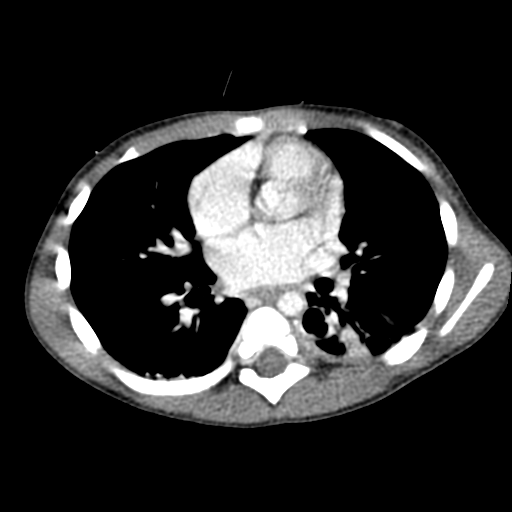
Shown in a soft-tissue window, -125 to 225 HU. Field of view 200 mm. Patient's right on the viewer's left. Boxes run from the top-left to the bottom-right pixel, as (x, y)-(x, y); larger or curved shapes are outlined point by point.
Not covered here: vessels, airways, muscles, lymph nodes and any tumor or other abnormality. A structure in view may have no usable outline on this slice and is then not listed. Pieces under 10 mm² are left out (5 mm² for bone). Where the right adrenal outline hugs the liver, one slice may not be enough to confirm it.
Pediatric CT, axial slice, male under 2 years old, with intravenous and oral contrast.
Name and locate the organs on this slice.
Spinal canal: (256, 348)-(285, 376). Right lung at outline (217, 136) (232, 136) (242, 141) (191, 177) (185, 192) (185, 207) (193, 226) (192, 236) (189, 239) (185, 237) (172, 224) (167, 228) (167, 235) (173, 242) (170, 245) (156, 236) (153, 244) (137, 250) (137, 256) (142, 260) (151, 254) (179, 259) (190, 256) (197, 247) (203, 263) (214, 276) (214, 280) (206, 284) (214, 305) (220, 306) (234, 298) (243, 304) (245, 314) (225, 356) (210, 371) (188, 375) (183, 371) (175, 375) (159, 371) (153, 373) (147, 369) (135, 371) (103, 345) (74, 298) (70, 261) (72, 228) (96, 186) (117, 166) (168, 144) with a hole (186, 279) (200, 287) (186, 297) (189, 305) (198, 305) (202, 309) (200, 329) (195, 336) (192, 329) (181, 329) (171, 334) (169, 330) (177, 323) (177, 306) (163, 308) (157, 301) (168, 291) (181, 292) (181, 284). The left lung is at (303, 309)-(326, 335); outline (326, 128) (357, 132) (396, 154) (423, 177) (439, 209) (447, 254) (431, 303) (420, 320) (379, 353) (370, 349) (367, 343) (369, 335) (359, 322) (355, 319) (348, 321) (342, 316) (348, 310) (348, 291) (355, 265) (352, 263) (344, 268) (340, 265) (341, 259) (350, 253) (340, 238) (346, 212) (344, 180) (331, 158) (308, 135) (312, 130); (315, 278)-(336, 307); (319, 338)-(342, 353). Heart at outline (281, 136) (298, 138) (314, 145) (339, 175) (344, 211) (337, 238) (347, 253) (340, 255) (336, 264) (305, 281) (227, 291) (204, 257) (204, 240) (198, 236) (189, 203) (190, 185) (194, 177) (247, 142) (267, 143). Esophagus at (256, 288)-(278, 304). Bones: (55, 247)-(70, 289); (63, 186)-(89, 223); outline (71, 307) (84, 318) (95, 334) (99, 342) (99, 347) (95, 353) (92, 353) (86, 349) (75, 332) (70, 318) (69, 309); outline (228, 360) (231, 363) (229, 370) (215, 383) (200, 391) (181, 395) (155, 395) (140, 392) (127, 385) (113, 370) (116, 368) (153, 381) (188, 380) (210, 374) (224, 365); (236, 117)-(262, 133); (237, 307)-(297, 360); outline (291, 363) (297, 363) (305, 366) (308, 368) (308, 372) (287, 388) (275, 403) (271, 402) (257, 390) (243, 383) (239, 378) (241, 371) (245, 368) (252, 370) (260, 378) (272, 378) (283, 373) (288, 365); outline (371, 130) (382, 133) (403, 146) (425, 168) (419, 169) (411, 164) (398, 153) (376, 139) (370, 133); outline (423, 328) (425, 329) (426, 333) (416, 351) (409, 358) (400, 363) (389, 363) (384, 357) (386, 353) (404, 338) (418, 332); (435, 270)-(454, 312); (441, 202)-(457, 244); outline (488, 263) (490, 263) (493, 266) (490, 278) (462, 312) (451, 329) (446, 333) (442, 334) (442, 328) (465, 299) (480, 271). Skin surface: outline (289, 103) (343, 107) (386, 118) (414, 132) (434, 151) (478, 215) (510, 245) (511, 279) (506, 301) (510, 301) (510, 305) (493, 326) (458, 355) (370, 405) (325, 419) (256, 428) (213, 426) (151, 413) (99, 391) (64, 368) (34, 334) (26, 314) (24, 294) (28, 268) (38, 240) (76, 174) (112, 142) (147, 124) (194, 112).